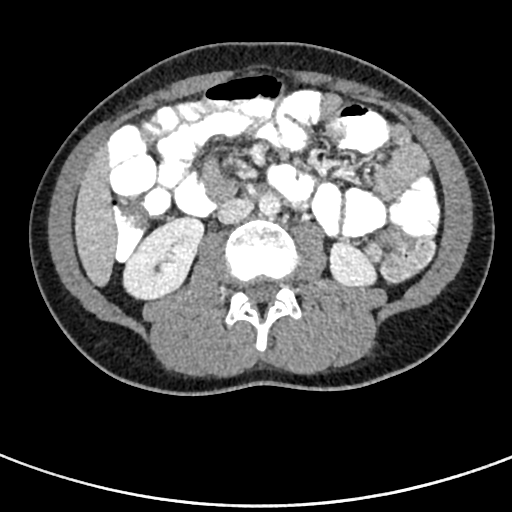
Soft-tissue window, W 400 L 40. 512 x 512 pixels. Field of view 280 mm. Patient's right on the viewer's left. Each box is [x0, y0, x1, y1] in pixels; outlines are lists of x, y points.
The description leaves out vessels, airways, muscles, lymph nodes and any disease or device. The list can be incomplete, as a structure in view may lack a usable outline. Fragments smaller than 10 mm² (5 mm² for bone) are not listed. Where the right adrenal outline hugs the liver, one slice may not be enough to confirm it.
Axial CT, 13-year-old male, with contrast.
Anatomy:
| Structure | Location |
|---|---|
| Liver | outline 103,146 106,150 109,208 115,225 115,248 109,278 101,287 91,280 80,258 75,237 75,216 84,173 94,155 |
| Small intestine | outline 258,71 280,75 290,91 312,88 342,94 375,108 393,123 403,122 422,144 433,173 439,203 439,225 435,237 417,235 387,249 372,237 358,243 345,238 331,238 307,209 289,209 270,189 265,189 256,198 234,197 208,215 198,217 181,211 170,189 157,181 130,195 122,195 111,188 108,138 114,131 167,105 186,123 202,120 210,112 202,97 206,87 |
| Large intestine | outline 156,184 168,190 171,196 171,205 147,229 127,259 124,262 119,262 116,258 118,229 112,210 110,193 129,198 146,192; [173, 98, 208, 121]; [364, 238, 437, 283] |
| Right kidney | outline 188,215 202,222 203,232 191,265 179,287 155,299 141,300 132,297 123,285 123,271 127,261 154,229 |
| Left kidney | [330, 241, 375, 286] |
| Bones | outline 254,220 270,221 277,224 292,240 297,257 296,263 289,273 279,278 262,273 242,280 231,272 226,257 226,245 230,235 240,226; outline 285,287 293,293 301,315 298,318 295,318 290,314 287,314 280,316 273,321 268,328 266,345 263,350 256,347 258,332 257,328 251,322 237,319 231,324 227,323 226,318 230,311 232,297 235,294 240,292 247,297 250,308 257,314 258,322 263,324 266,321 270,308 277,300 276,295 |
| Skin surface | outline 218,42 303,42 338,50 374,64 424,96 451,123 471,151 485,179 493,208 495,232 491,261 481,290 463,322 424,361 376,383 340,391 310,391 264,384 212,395 170,395 135,387 105,373 72,344 54,320 36,282 28,243 32,203 50,161 76,125 125,82 165,58 |